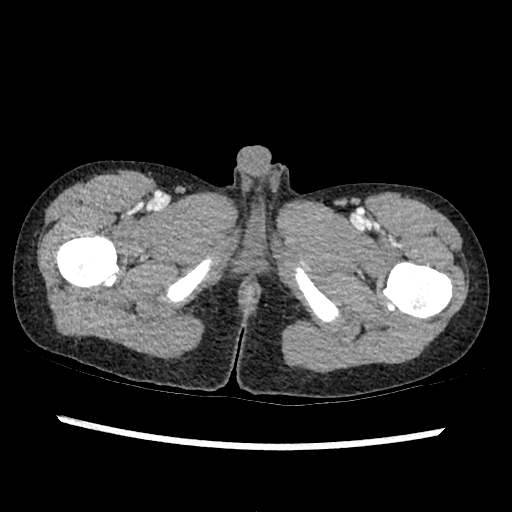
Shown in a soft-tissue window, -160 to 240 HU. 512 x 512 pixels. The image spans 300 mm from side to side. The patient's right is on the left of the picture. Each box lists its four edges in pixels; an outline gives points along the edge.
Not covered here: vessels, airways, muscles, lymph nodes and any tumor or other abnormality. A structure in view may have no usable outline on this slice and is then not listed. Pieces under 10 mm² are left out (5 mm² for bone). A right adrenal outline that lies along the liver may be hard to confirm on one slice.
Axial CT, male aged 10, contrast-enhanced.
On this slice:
[{"structure": "right proximal femur", "location": ["left=58, top=238, right=117, bottom=285"]},
{"structure": "left proximal femur", "location": ["outline (399, 264) (428, 267) (446, 276) (450, 283) (450, 295) (446, 304) (439, 311) (426, 316) (413, 315) (397, 306) (384, 293) (384, 290) (391, 272)"]},
{"structure": "other bones", "location": ["outline (207, 259) (209, 259) (210, 262) (208, 270) (203, 278) (183, 299) (179, 301) (172, 301) (167, 295) (170, 286)", "outline (297, 268) (302, 269) (317, 289) (334, 304) (338, 311) (338, 314) (332, 320) (325, 321) (314, 312) (297, 282) (295, 275) (297, 273)"]},
{"structure": "outer skin contour", "location": ["outline (251, 146) (265, 149) (286, 170) (292, 183) (303, 191) (367, 182) (401, 184) (434, 192) (453, 205) (477, 238) (489, 279) (485, 319) (467, 351) (437, 373) (401, 387) (353, 397) (307, 399) (255, 395) (233, 384) (212, 391) (195, 391) (130, 381) (50, 353) (31, 340) (18, 319) (14, 303) (14, 251) (26, 215) (54, 181) (91, 162) (130, 160) (170, 166) (221, 184) (231, 177) (239, 154)"]}]